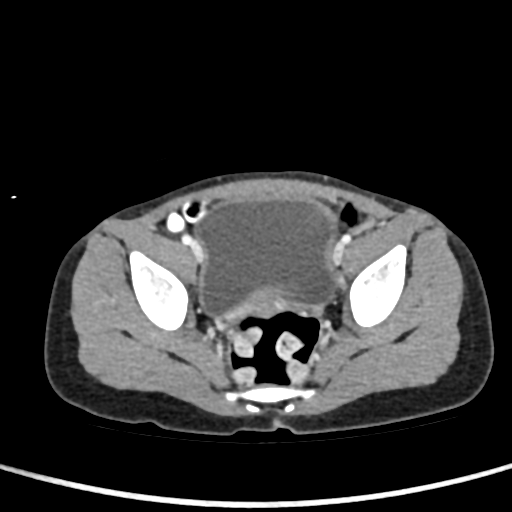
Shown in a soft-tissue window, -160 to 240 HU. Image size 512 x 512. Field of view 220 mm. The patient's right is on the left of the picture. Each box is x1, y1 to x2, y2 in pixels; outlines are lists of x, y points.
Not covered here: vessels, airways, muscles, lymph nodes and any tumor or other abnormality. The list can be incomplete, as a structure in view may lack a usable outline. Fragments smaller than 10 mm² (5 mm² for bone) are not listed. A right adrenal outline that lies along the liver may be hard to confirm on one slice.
Transverse CT slice, girl aged 3, with contrast.
Anatomy:
Large bowel: outline [193, 198, 201, 198, 205, 200, 207, 208, 205, 212, 191, 223, 186, 223, 180, 231, 176, 233, 168, 231, 165, 226, 165, 221, 168, 215, 174, 210, 181, 207, 188, 200]; x1=337 y1=199 x2=361 y2=229
Bladder: outline [262, 196, 308, 197, 332, 211, 336, 222, 331, 253, 335, 292, 328, 302, 308, 306, 287, 302, 265, 287, 232, 311, 211, 317, 200, 305, 204, 249, 194, 233, 194, 224, 217, 203]
Rectum: outline [284, 309, 313, 314, 321, 321, 319, 342, 304, 383, 301, 386, 237, 385, 228, 364, 225, 342, 228, 325, 236, 318]
Uterus with cervix: outline [265, 289, 271, 290, 280, 300, 288, 305, 282, 308, 251, 312, 236, 317, 231, 315, 233, 312]
Bone: outline [136, 252, 170, 272, 184, 287, 187, 294, 187, 306, 184, 318, 177, 327, 165, 329, 157, 325, 142, 309, 134, 290, 130, 266, 130, 257]; x1=226 y1=388 x2=313 y2=403; x1=250 y1=406 x2=257 y2=410; x1=286 y1=406 x2=291 y2=411; outline [398, 246, 405, 251, 403, 285, 399, 297, 385, 318, 373, 325, 362, 325, 355, 319, 352, 312, 350, 304, 351, 287, 356, 278, 367, 267]
Body surface (skin): outline [260, 170, 325, 174, 402, 200, 438, 218, 461, 240, 481, 275, 493, 330, 493, 359, 489, 374, 472, 399, 442, 413, 367, 429, 317, 435, 261, 432, 194, 435, 104, 419, 69, 403, 58, 394, 46, 371, 44, 334, 54, 280, 68, 251, 87, 232, 119, 210, 213, 176]